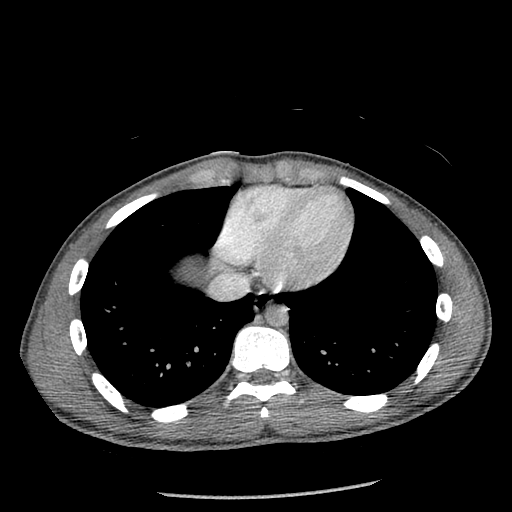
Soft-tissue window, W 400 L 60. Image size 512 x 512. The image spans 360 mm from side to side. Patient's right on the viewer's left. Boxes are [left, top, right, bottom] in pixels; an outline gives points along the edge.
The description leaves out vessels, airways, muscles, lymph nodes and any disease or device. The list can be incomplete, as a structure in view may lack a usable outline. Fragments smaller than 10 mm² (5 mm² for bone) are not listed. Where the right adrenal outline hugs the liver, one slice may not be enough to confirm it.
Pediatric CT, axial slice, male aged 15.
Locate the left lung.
Outline 350,188 382,204 414,236 433,269 437,286 433,331 415,368 390,389 365,395 337,391 304,372 292,350 291,308 278,298 280,294 302,292 317,286 340,267 356,224 354,206 347,193.
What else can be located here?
- Right lung: outline 221,186 234,186 236,189 227,203 215,240 205,250 193,247 177,256 163,269 163,279 170,287 199,292 215,302 234,302 251,295 253,318 236,331 223,370 204,389 170,405 144,405 119,391 90,352 80,307 88,269 115,228 143,206 183,190 with a hole 168,361 172,366 166,372 164,366
- Liver: [170, 255, 217, 287]
- Heart: outline 255,184 332,184 345,192 353,208 353,227 341,261 328,276 305,289 276,292 224,265 213,255 215,241 232,198 242,188
- Spinal canal: [250, 370, 273, 384]
- Esophagus: [253, 289, 273, 312]
- Skeleton: [68, 260, 87, 293]; [70, 320, 85, 353]; outline 95,374 99,374 102,376 119,393 125,408 124,411 114,406 100,393 92,379 92,377; outline 151,194 153,195 152,199 133,211 118,223 111,226 108,225 108,221 110,218 120,208 140,197; [153, 405, 186, 422]; outline 281,381 287,382 293,388 294,391 292,393 276,393 266,400 261,400 253,395 245,393 231,398 229,396 236,386 241,382 246,382 254,386 270,386; [233, 326, 289, 371]; [260, 408, 267, 417]; outline 342,178 354,180 379,192 387,199 387,201 384,203 351,186 343,184 341,182; [345, 394, 386, 412]; outline 435,344 438,347 438,352 433,364 427,373 420,380 416,381 418,375 418,365 420,361 428,349; outline 425,236 430,238 439,248 443,259 443,262 440,265 431,261 424,251 421,244 421,240; [436, 294, 451, 320]
- Outer skin contour: outline 220,151 258,157 274,152 297,151 333,158 401,190 446,225 475,262 491,312 489,347 469,383 440,406 411,421 367,435 323,443 270,443 237,449 159,451 116,445 64,423 34,383 20,349 34,298 52,260 71,232 113,195 160,170